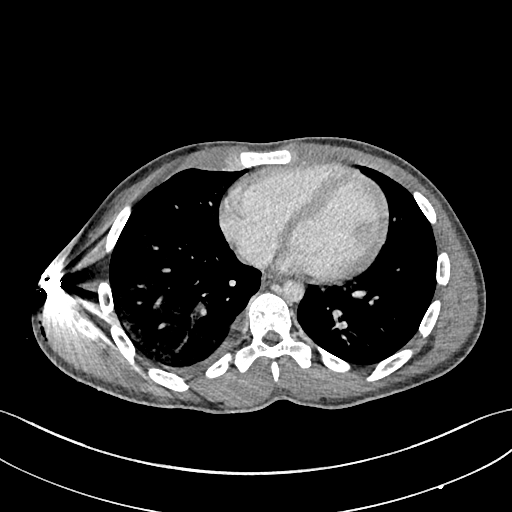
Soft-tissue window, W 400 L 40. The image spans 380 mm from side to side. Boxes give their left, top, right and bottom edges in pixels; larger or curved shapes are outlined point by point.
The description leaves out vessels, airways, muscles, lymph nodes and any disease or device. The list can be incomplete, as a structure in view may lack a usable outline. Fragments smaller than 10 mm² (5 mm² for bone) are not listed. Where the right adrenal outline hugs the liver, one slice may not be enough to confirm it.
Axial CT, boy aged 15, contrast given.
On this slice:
Vertebral canal: left=263, top=332, right=278, bottom=343
Right lung: outline (191, 168) (240, 174) (221, 195) (217, 224) (236, 258) (260, 272) (258, 289) (233, 320) (225, 324) (225, 336) (219, 342) (219, 334) (199, 336) (212, 348) (217, 345) (200, 359) (192, 353) (186, 354) (184, 346) (196, 321) (208, 315) (208, 307) (201, 300) (189, 313) (189, 328) (183, 332) (175, 319) (184, 312) (184, 303) (172, 304) (168, 308) (164, 295) (156, 295) (151, 309) (162, 314) (163, 318) (151, 332) (152, 338) (147, 340) (142, 330) (130, 320) (130, 314) (124, 307) (115, 306) (110, 283) (112, 253) (136, 205) (175, 174) with a hole (163, 267) (172, 270) (163, 274) (160, 271) with a hole (229, 279) (236, 281) (233, 287) (227, 284) with a hole (136, 282) (145, 282) (148, 290) (130, 292) (127, 287) with a hole (137, 299) (145, 301) (138, 306) (135, 303)
Left lung: outline (363, 168) (390, 178) (413, 197) (431, 227) (437, 257) (435, 288) (416, 331) (397, 350) (374, 363) (353, 363) (329, 352) (302, 328) (298, 320) (298, 306) (310, 286) (323, 293) (330, 288) (340, 287) (344, 291) (348, 285) (351, 288) (372, 265) (386, 242) (390, 224) (388, 200) (380, 185) (363, 172) with a hole (354, 289) (366, 289) (368, 292) (363, 299) (356, 300) (350, 293) with a hole (374, 295) (380, 297) (371, 306) (367, 301) with a hole (336, 307) (343, 312) (342, 318) (348, 323) (345, 330) (331, 328) (331, 310)
Heart: outline (320, 165) (342, 165) (356, 170) (370, 179) (385, 198) (387, 232) (369, 265) (342, 283) (325, 284) (258, 267) (243, 260) (228, 243) (220, 225) (220, 205) (230, 188) (245, 175) (261, 168)
Esophagus: left=263, top=272, right=286, bottom=286
Bone: left=77, top=320, right=97, bottom=338; left=98, top=283, right=113, bottom=315; outline (126, 207) (128, 207) (129, 209) (129, 215) (115, 243) (111, 249) (107, 251) (107, 235) (118, 214); outline (114, 324) (123, 331) (134, 348) (132, 364) (124, 357) (117, 348) (116, 343) (112, 337) (111, 329); outline (152, 368) (175, 374) (182, 379) (187, 388) (183, 391) (176, 391) (159, 384) (149, 376) (149, 371); outline (226, 354) (229, 354) (230, 356) (230, 359) (227, 362) (226, 370) (219, 376) (211, 378) (207, 376) (206, 372) (208, 368); outline (267, 293) (279, 297) (285, 303) (290, 314) (289, 336) (295, 342) (301, 342) (309, 346) (311, 355) (309, 358) (310, 365) (307, 368) (301, 367) (289, 354) (275, 357) (258, 356) (243, 372) (236, 365) (236, 354) (243, 348) (248, 347) (254, 338) (250, 329) (249, 307) (257, 297) with a hole (272, 328) (283, 339) (278, 344) (270, 347) (262, 342) (261, 337) (268, 329); left=240, top=150, right=290, bottom=167; left=271, top=362, right=279, bottom=380; outline (319, 347) (344, 361) (349, 366) (348, 369) (342, 372) (330, 369) (324, 363) (322, 355) (318, 349); outline (403, 350) (411, 351) (410, 356) (403, 364) (379, 379) (375, 379) (372, 381) (368, 380) (368, 378) (380, 362); outline (415, 192) (421, 194) (434, 209) (436, 215) (434, 222) (431, 222) (420, 208) (414, 197); outline (437, 300) (440, 303) (437, 318) (430, 332) (426, 336) (424, 336) (419, 329) (420, 324) (428, 308) (432, 303); left=436, top=253, right=450, bottom=284
Body surface (skin): outline (312, 136) (357, 140) (398, 156) (426, 177) (453, 210) (475, 251) (485, 288) (481, 330) (469, 352) (454, 367) (424, 383) (348, 407) (314, 407) (280, 400) (253, 411) (212, 413) (129, 401) (78, 381) (49, 359) (38, 342) (33, 324) (34, 313) (44, 299) (43, 275) (123, 180) (159, 156) (192, 144) (277, 142)